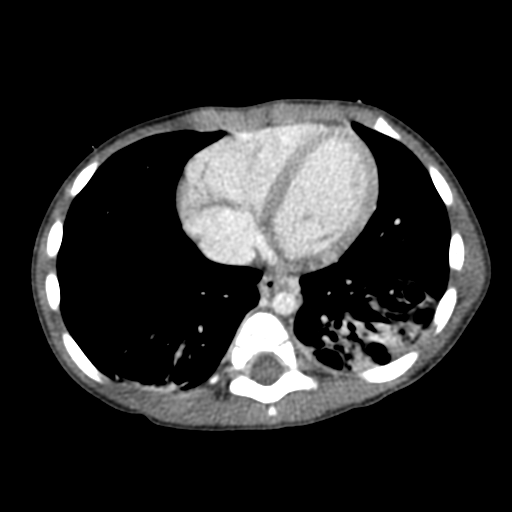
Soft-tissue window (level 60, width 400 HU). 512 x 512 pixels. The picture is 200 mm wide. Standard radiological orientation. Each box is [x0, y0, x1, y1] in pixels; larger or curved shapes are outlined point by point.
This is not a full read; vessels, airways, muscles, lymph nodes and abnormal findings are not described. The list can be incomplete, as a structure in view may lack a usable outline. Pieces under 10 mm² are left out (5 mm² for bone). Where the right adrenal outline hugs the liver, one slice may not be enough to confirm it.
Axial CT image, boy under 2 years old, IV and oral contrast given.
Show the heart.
Outline 303,124 350,128 369,152 377,173 377,197 375,209 361,230 335,261 306,271 285,272 251,264 227,264 206,256 184,230 176,204 178,184 188,161 196,153 231,134.
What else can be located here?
- Right lung: outline 185,130 220,132 221,136 192,154 181,169 173,196 181,230 210,262 260,272 255,283 259,297 241,318 215,368 196,385 188,379 177,382 169,373 159,383 144,383 115,372 109,375 91,361 62,315 58,254 66,217 74,199 112,155 145,138 with a hole 184,338 187,339 184,354 173,367 171,357
- Spinal canal: [248, 352, 281, 384]
- Esophagus: [259, 273, 280, 298]
- Left lung: outline 354,123 399,142 426,170 449,222 448,276 439,298 427,293 421,302 421,305 431,308 430,319 424,324 410,317 402,318 398,312 375,304 373,306 381,316 379,320 366,322 346,312 340,324 335,325 322,314 320,322 327,332 320,337 321,348 339,357 340,364 335,367 318,358 316,346 298,338 294,322 304,303 301,277 337,262 361,233 377,206 378,166 368,145 354,129
- Bones: [45, 274, 59, 309]; [47, 221, 62, 256]; outline 64,334 67,334 75,342 95,368 98,373 99,380 96,380 86,374 72,359 63,341; [70, 162, 96, 195]; outline 258,312 271,314 280,322 293,348 296,369 310,378 315,383 315,387 290,391 278,400 267,403 235,394 230,390 231,382 238,376 246,376 256,383 269,386 290,369 272,351 260,351 246,362 244,368 233,368 231,350 239,331 243,323; outline 411,352 415,352 417,354 415,360 403,373 391,380 384,382 371,382 361,375 368,369 376,366 384,366; [374, 118, 399, 138]; [430, 167, 452, 204]; [434, 288, 456, 332]; [449, 233, 464, 269]
- Skin surface: outline 290,98 346,100 376,108 404,125 442,160 475,214 489,255 489,283 472,319 441,360 411,384 369,405 306,425 239,431 179,429 155,423 100,400 80,385 58,360 34,300 33,254 38,233 52,203 84,163 115,140 142,126 196,108